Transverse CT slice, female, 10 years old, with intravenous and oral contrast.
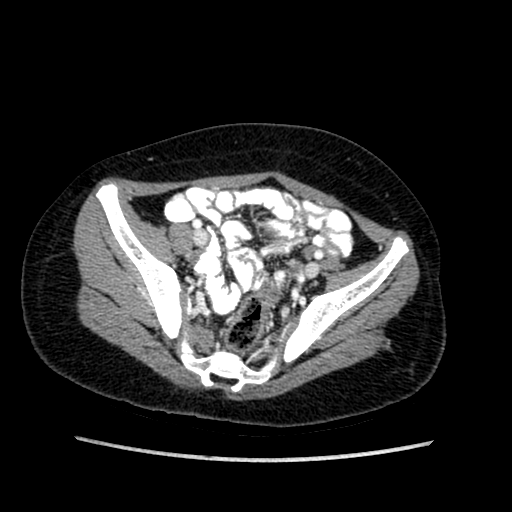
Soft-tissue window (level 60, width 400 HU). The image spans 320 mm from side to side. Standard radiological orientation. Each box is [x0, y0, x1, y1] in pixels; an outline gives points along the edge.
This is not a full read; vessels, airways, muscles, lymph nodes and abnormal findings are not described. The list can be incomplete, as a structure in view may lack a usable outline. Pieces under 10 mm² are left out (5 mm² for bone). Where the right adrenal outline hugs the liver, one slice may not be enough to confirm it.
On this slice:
Small intestine: outline 190,186 213,190 272,188 303,201 342,210 352,223 354,241 351,252 347,257 335,257 327,255 313,243 303,243 285,254 266,255 263,261 269,275 262,279 257,289 244,292 233,310 218,314 207,295 205,278 193,270 208,242 206,225 210,221 201,214 179,223 170,222 164,216 166,200; [274, 270, 286, 291]
Rectum: [224, 316, 262, 352]
Large intestine: outline 266,278 272,279 277,286 277,295 269,306 267,318 264,319 251,314 238,314 237,311 242,301 248,295 255,294 258,292
Skeleton: outline 109,184 117,188 118,202 123,216 139,242 155,258 175,272 180,286 181,308 181,323 175,337 169,337 163,330 156,311 149,302 150,297 141,274 115,238 104,208 96,196 102,186; outline 184,340 196,359 207,358 217,351 224,351 237,356 245,366 255,372 259,372 274,359 275,363 270,370 269,377 261,383 245,383 240,389 233,391 231,387 239,381 237,378 225,377 210,372 209,379 212,384 206,386 202,383 201,377 188,369 182,361 181,355 183,352 181,344; outline 397,237 405,242 408,250 383,281 369,295 339,315 320,334 319,338 299,355 286,361 284,359 286,343 298,326 303,311 312,300 319,295 349,285 370,272 385,257
Outer skin contour: outline 242,122 309,126 343,136 386,164 425,210 439,243 447,339 436,371 414,395 367,415 324,425 289,429 240,425 147,411 101,397 53,372 34,350 22,318 22,264 36,224 66,187 83,171 110,156 185,132